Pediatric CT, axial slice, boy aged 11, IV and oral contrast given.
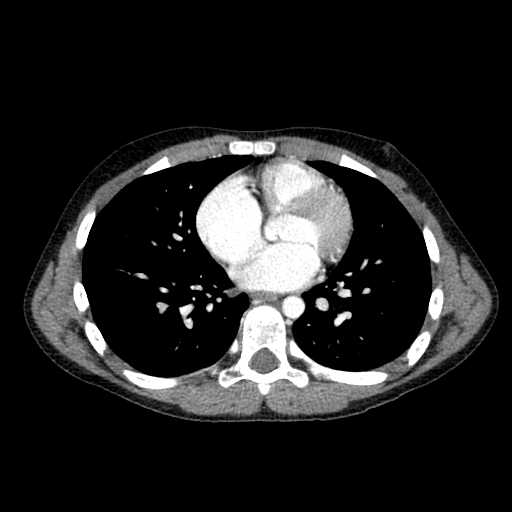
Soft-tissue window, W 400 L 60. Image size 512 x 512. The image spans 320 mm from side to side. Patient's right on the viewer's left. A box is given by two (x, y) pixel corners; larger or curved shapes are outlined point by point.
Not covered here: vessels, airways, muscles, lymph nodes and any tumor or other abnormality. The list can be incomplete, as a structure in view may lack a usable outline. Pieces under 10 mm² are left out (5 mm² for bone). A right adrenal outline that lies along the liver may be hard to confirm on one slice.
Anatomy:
Vertebral canal: (251, 351)-(276, 371). Right lung: outline (224, 156) (249, 156) (251, 159) (220, 179) (201, 198) (195, 210) (194, 224) (199, 241) (223, 270) (227, 283) (221, 288) (214, 283) (211, 285) (220, 292) (217, 295) (206, 291) (197, 281) (188, 287) (192, 292) (212, 299) (203, 308) (208, 314) (214, 310) (215, 303) (234, 300) (242, 295) (246, 296) (247, 305) (239, 316) (237, 329) (227, 348) (212, 363) (177, 374) (148, 373) (112, 348) (94, 318) (83, 273) (84, 250) (90, 231) (102, 211) (139, 178) (181, 164) with a hole (180, 209) (184, 211) (180, 228) (177, 225) with a hole (173, 231) (179, 233) (184, 241) (177, 242) (171, 236) with a hole (113, 267) (143, 271) (151, 278) (141, 280) (113, 270) with a hole (158, 285) (168, 287) (170, 293) (159, 292) with a hole (192, 293) (197, 298) (192, 313) (195, 324) (192, 330) (188, 330) (182, 324) (176, 325) (179, 319) (177, 306) (190, 301) with a hole (158, 300) (170, 304) (170, 310) (162, 316) (153, 305). Left lung at outline (315, 162) (328, 162) (354, 170) (384, 186) (413, 221) (425, 245) (430, 289) (419, 329) (400, 353) (376, 365) (347, 368) (322, 363) (310, 356) (294, 336) (294, 324) (308, 306) (304, 296) (307, 292) (321, 285) (330, 287) (338, 298) (354, 295) (343, 279) (336, 279) (333, 285) (330, 282) (354, 234) (352, 206) (343, 187) (315, 167) with a hole (364, 257) (370, 260) (359, 272) (357, 269) with a hole (366, 285) (372, 291) (364, 296) (360, 292) with a hole (318, 295) (327, 297) (336, 309) (320, 312) (314, 308) (313, 299) with a hole (342, 308) (349, 309) (352, 318) (334, 328) (331, 320). Heart: outline (279, 156) (299, 160) (333, 181) (349, 202) (353, 229) (339, 260) (325, 266) (326, 277) (323, 280) (291, 294) (263, 288) (241, 290) (202, 242) (196, 228) (197, 211) (204, 198) (231, 174). Esophagus: (250, 291)-(279, 303). Bone: (73, 282)-(88, 311); outline (92, 212) (94, 213) (93, 221) (89, 228) (85, 243) (82, 247) (79, 248) (76, 246) (77, 231) (85, 216) (88, 213); outline (87, 322) (92, 323) (101, 334) (105, 343) (104, 349) (101, 353) (99, 353) (92, 345) (86, 334) (85, 325); outline (125, 370) (157, 378) (173, 379) (176, 382) (174, 385) (167, 388) (145, 388) (131, 381) (125, 375); (144, 157)-(169, 173); outline (260, 304) (272, 307) (281, 315) (285, 329) (286, 359) (293, 369) (305, 373) (307, 383) (304, 386) (299, 387) (286, 378) (280, 378) (271, 382) (268, 391) (263, 394) (258, 384) (250, 379) (239, 379) (227, 387) (219, 382) (220, 373) (234, 367) (240, 359) (246, 315) with a hole (265, 346) (276, 355) (280, 364) (273, 371) (260, 374) (249, 368) (248, 361) (255, 351); (230, 142)-(275, 153); (231, 341)-(237, 351); outline (291, 341) (311, 361) (324, 368) (345, 372) (374, 371) (384, 373) (386, 376) (382, 381) (375, 384) (358, 385) (339, 382) (327, 377) (322, 373) (315, 374) (312, 371) (312, 365) (309, 362) (302, 357) (293, 355) (290, 352) (289, 348); outline (343, 155) (365, 166) (375, 176) (369, 175) (345, 165) (341, 165) (340, 160); outline (424, 332) (427, 332) (429, 334) (428, 344) (418, 359) (410, 365) (407, 356) (408, 351) (415, 340); outline (425, 228) (427, 228) (431, 232) (437, 245) (439, 260) (436, 262) (430, 257) (428, 253) (423, 233); (429, 289)-(443, 318). Body surface (skin) at outline (184, 126) (231, 130) (316, 126) (345, 130) (392, 145) (431, 185) (495, 284) (498, 309) (484, 338) (459, 364) (422, 387) (356, 415) (317, 421) (219, 423) (181, 419) (132, 403) (66, 372) (42, 350) (24, 317) (24, 295) (40, 255) (68, 201) (104, 159) (133, 140).